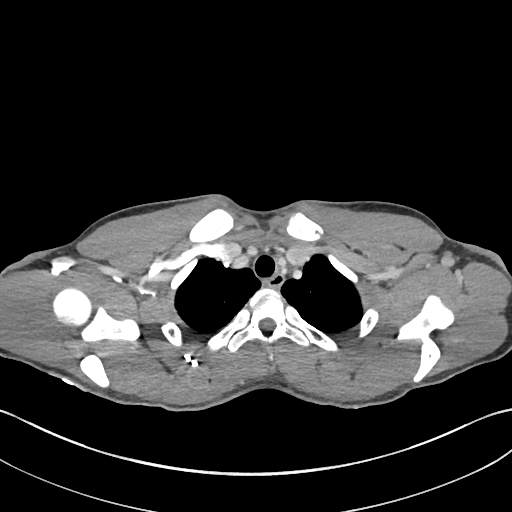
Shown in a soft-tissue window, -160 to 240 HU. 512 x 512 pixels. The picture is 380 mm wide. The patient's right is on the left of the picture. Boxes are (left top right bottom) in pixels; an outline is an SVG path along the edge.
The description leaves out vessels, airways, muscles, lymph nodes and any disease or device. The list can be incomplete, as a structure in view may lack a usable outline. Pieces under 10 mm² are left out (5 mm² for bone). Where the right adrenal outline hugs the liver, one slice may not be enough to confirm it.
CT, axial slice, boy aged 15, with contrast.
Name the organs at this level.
Right lung, vertebral canal, esophagus and left lung.
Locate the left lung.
Outline M317 254L324 256L352 284L359 297L361 317L350 327L339 331H323L309 323L284 296V283L287 280H299L306 263Z.
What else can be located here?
- Right lung: outline M207 258L220 262L225 268L232 270L248 268L259 281V286L224 325L212 331H199L189 325L178 312L176 293L198 262Z
- Vertebral canal: (259 317 275 331)
- Esophagus: (263 274 284 287)
- Bone: (54 289 90 324); outline M89 355L96 356L101 362L109 382L106 386L99 385L82 371L80 363L85 357Z; outline M101 307L110 317L115 320H133L139 331L138 336L134 340L110 338H102L94 341L85 340L82 337V332L92 322L98 309Z; (162 322 181 345); outline M194 259L196 260V263L193 268L175 288H172L171 282L174 276L188 262Z; (190 209 233 242); outline M266 288L279 295L284 312L288 306L293 308L304 321L328 337L336 348L327 350L309 340L307 345H304L289 337L280 336L271 341L254 337L246 340L234 351H231L226 344L212 349L209 341L244 309L249 313L244 327L250 324L254 310L266 300V297L262 296L253 306L250 305V300L258 291Z with a hole M264 317H270L276 323L275 329L268 337L262 334L257 325Z; (287 213 322 240); outline M329 255H332L354 273L357 277V280L353 281L340 272L330 261L328 257Z; (360 309 378 336); outline M431 295L436 296L452 313L453 320L444 328H434L428 334V337L437 346L440 356L429 371L421 379L415 381L414 376L419 369L423 342L420 338L398 339V336L400 329L421 311L425 301Z
- Body surface (skin): outline M207 194L225 196L252 210H271L301 200L380 201L417 210L449 237L493 252L510 270V352L440 383L418 387L377 405L338 407L313 403L275 389H257L211 407L188 411L112 401L31 365L0 356V272L3 268L35 252L62 246L96 221L119 210Z